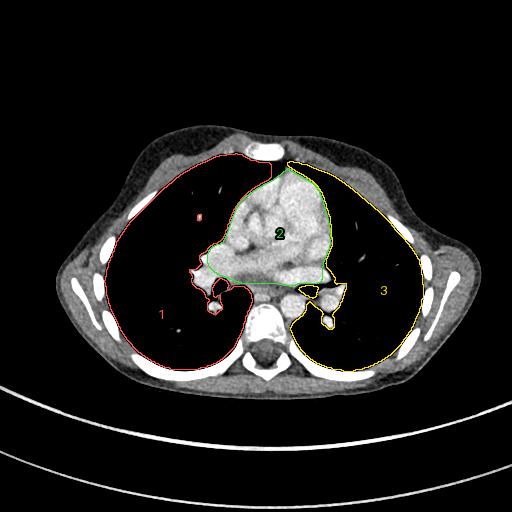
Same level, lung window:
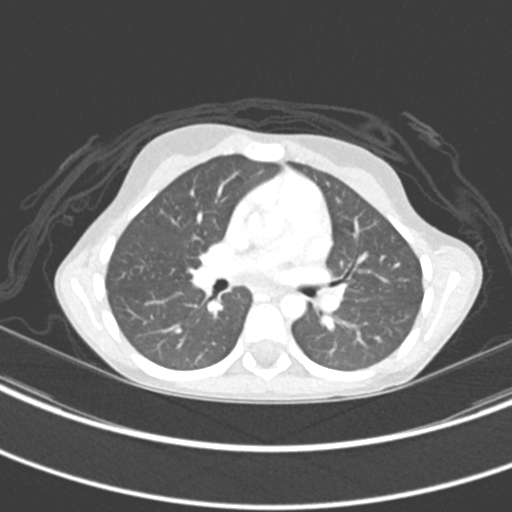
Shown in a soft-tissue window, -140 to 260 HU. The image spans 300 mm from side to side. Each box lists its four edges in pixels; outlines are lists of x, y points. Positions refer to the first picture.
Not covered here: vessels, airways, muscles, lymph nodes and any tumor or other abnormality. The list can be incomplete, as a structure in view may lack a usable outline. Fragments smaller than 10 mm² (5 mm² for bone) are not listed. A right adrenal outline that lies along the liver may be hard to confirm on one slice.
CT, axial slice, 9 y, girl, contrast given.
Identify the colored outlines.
1: right lung
2: heart
3: left lung
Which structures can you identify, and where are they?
- Right lung: outline (235, 153) (251, 160) (269, 162) (271, 177) (240, 200) (223, 238) (202, 253) (199, 256) (201, 264) (189, 271) (192, 283) (209, 299) (207, 309) (214, 314) (222, 308) (220, 296) (214, 297) (212, 291) (219, 278) (227, 281) (228, 289) (233, 286) (247, 288) (252, 302) (234, 347) (222, 359) (198, 369) (170, 369) (138, 352) (120, 330) (106, 295) (104, 280) (108, 262) (126, 226) (164, 187) (197, 164) (215, 156)
- Heart: outline (287, 168) (312, 182) (323, 200) (331, 239) (321, 281) (292, 286) (241, 283) (214, 272) (207, 263) (208, 250) (223, 241) (239, 202)
- Spinal canal: outline (265, 339) (274, 342) (278, 350) (277, 357) (270, 363) (261, 363) (257, 361) (253, 354) (253, 349) (256, 343)
- Esophagus: left=253, top=285, right=283, bottom=297
- Left lung: outline (289, 161) (327, 172) (352, 188) (391, 223) (419, 259) (423, 298) (413, 326) (390, 355) (368, 367) (343, 371) (316, 363) (300, 349) (290, 330) (309, 301) (322, 311) (321, 322) (331, 329) (334, 326) (332, 314) (342, 300) (346, 284) (336, 284) (326, 267) (332, 238) (330, 217) (322, 193) (311, 180) (289, 167); left=298, top=285, right=318, bottom=298
- Bones: outline (73, 278) (76, 279) (85, 294) (91, 307) (91, 310) (93, 312) (95, 320) (100, 326) (99, 329) (93, 324) (84, 303) (73, 290) (71, 284); left=93, top=274, right=103, bottom=299; left=100, top=237, right=114, bottom=263; left=102, top=311, right=119, bottom=339; outline (153, 192) (154, 195) (134, 215) (129, 218) (128, 215) (131, 210) (145, 197); outline (239, 341) (241, 341) (242, 352) (224, 371) (215, 375) (199, 379) (178, 381) (155, 377) (144, 371) (132, 358) (132, 355) (136, 354) (168, 370) (188, 372) (208, 368) (222, 361) (235, 349); outline (247, 353) (249, 353) (253, 358) (255, 362) (254, 366) (257, 369) (274, 369) (277, 366) (277, 361) (279, 357) (283, 353) (287, 355) (289, 359) (289, 365) (270, 379) (266, 380) (249, 370) (244, 365) (242, 360); outline (262, 304) (273, 306) (281, 316) (285, 333) (285, 339) (283, 342) (275, 341) (269, 337) (263, 337) (256, 341) (251, 341) (248, 339) (248, 334) (246, 332) (246, 324) (249, 315) (254, 308); outline (259, 144) (277, 144) (282, 148) (283, 153) (280, 157) (276, 159) (257, 159) (252, 156) (251, 151); outline (292, 341) (304, 356) (315, 364) (324, 368) (340, 372) (359, 372) (370, 370) (373, 373) (369, 377) (352, 381) (330, 380) (317, 376) (309, 371) (291, 353) (290, 342); outline (390, 216) (397, 220) (407, 229) (411, 237) (411, 240) (406, 238) (393, 224) (390, 220); outline (417, 328) (419, 329) (419, 334) (414, 344) (404, 356) (398, 358) (398, 353) (404, 341); left=420, top=255, right=432, bottom=279; left=422, top=288, right=433, bottom=315; outline (452, 272) (457, 272) (459, 274) (459, 281) (449, 293) (431, 335) (429, 338) (425, 339) (425, 335) (436, 318) (448, 278)
- Skin surface: outline (196, 125) (221, 125) (264, 134) (319, 136) (361, 148) (390, 168) (411, 207) (426, 223) (459, 241) (473, 253) (480, 271) (474, 299) (453, 332) (414, 375) (397, 385) (356, 397) (297, 402) (189, 397) (157, 391) (133, 381) (113, 367) (79, 333) (66, 314) (56, 290) (61, 265) (115, 199) (141, 152) (164, 134)